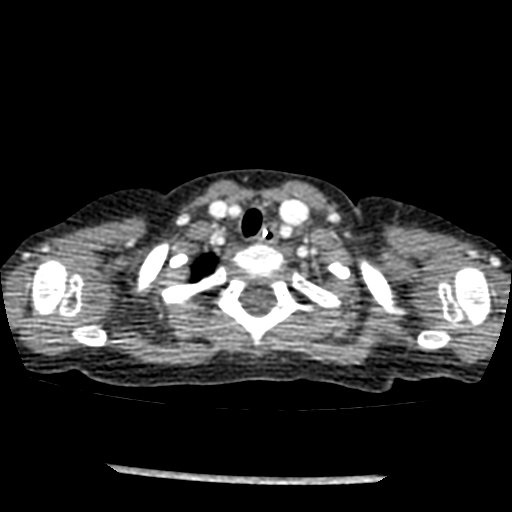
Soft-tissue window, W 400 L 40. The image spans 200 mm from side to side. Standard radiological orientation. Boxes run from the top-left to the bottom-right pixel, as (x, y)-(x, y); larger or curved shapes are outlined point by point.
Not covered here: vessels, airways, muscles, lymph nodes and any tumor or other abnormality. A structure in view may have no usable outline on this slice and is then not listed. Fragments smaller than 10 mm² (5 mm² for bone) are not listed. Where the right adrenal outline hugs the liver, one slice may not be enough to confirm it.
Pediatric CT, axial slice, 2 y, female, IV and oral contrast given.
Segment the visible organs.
[{"structure": "spinal canal", "location": ["(241, 281)-(273, 317)"]},
{"structure": "esophagus", "location": ["(261, 226)-(276, 241)"]},
{"structure": "bones", "location": ["(32, 261)-(71, 314)", "(59, 275)-(82, 316)", "(73, 326)-(106, 345)", "(140, 245)-(167, 287)", "outline (220, 268) (223, 268) (226, 273) (224, 281) (194, 292) (185, 298) (182, 304) (167, 303) (164, 299) (162, 294) (163, 291) (175, 284) (169, 283) (170, 282) (176, 284) (196, 284) (214, 274)", "(170, 253)-(187, 267)", "outline (232, 280) (243, 282) (244, 284) (237, 297) (237, 301) (250, 316) (263, 317) (273, 308) (281, 309) (283, 307) (279, 303) (272, 286) (278, 281) (282, 281) (285, 284) (287, 291) (296, 304) (308, 306) (310, 309) (308, 311) (302, 309) (294, 310) (287, 317) (267, 329) (256, 343) (252, 334) (243, 325) (235, 322) (235, 318) (224, 312) (219, 305) (223, 298) (222, 293) (230, 285)", "(234, 245)-(283, 275)", "outline (295, 273) (301, 276) (305, 281) (336, 296) (338, 303) (334, 306) (323, 306) (312, 300) (305, 293) (292, 284) (292, 277)", "(329, 262)-(349, 278)", "outline (365, 264) (379, 272) (385, 279) (388, 285) (390, 295) (389, 298) (392, 302) (390, 305) (393, 311) (386, 310) (377, 301) (368, 288) (363, 277) (362, 269) (362, 267)", "(418, 331)-(449, 348)", "(438, 268)-(489, 324)"]},
{"structure": "skin surface", "location": ["outline (246, 168) (303, 174) (357, 196) (379, 196) (412, 204) (509, 253) (511, 282) (506, 307) (510, 307) (510, 311) (482, 370) (463, 381) (409, 381) (381, 391) (358, 391) (314, 381) (120, 387) (72, 373) (44, 373) (26, 362) (1, 311) (5, 306) (1, 260) (30, 236) (112, 192) (130, 188) (170, 188) (206, 174)"]}]